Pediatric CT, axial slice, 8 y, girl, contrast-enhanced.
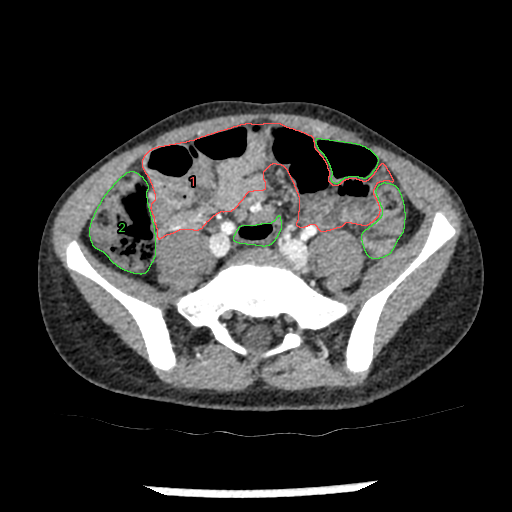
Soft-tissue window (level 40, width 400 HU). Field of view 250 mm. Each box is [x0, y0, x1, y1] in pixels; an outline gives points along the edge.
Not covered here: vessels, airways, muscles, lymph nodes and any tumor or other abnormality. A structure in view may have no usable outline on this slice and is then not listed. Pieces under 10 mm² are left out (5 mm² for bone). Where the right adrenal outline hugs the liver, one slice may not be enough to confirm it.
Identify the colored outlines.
1: small intestine
2: large intestine
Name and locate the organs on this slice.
- Large intestine: outline 129,171 138,173 148,185 146,196 155,233 155,256 148,270 141,274 117,266 92,245 89,236 91,220 102,198 113,184; outline 278,215 280,216 281,220 281,229 277,237 271,244 262,246 239,243 233,240 233,236 239,226 270,223; outline 316,138 351,142 365,146 377,156 377,165 372,173 366,178 349,176 345,177 338,183 334,183 330,179 332,174 330,166 324,155 318,149 315,142; outline 383,182 395,185 401,194 405,212 404,228 389,254 379,258 371,258 364,250 361,234 382,214 382,208 375,190 377,186
- Small intestine: outline 245,123 280,123 311,135 315,148 327,164 328,180 333,185 348,178 365,181 383,163 393,181 380,181 373,190 380,209 378,216 367,225 346,222 326,231 320,231 314,224 297,226 298,194 287,170 273,163 263,172 265,189 249,191 234,209 217,213 198,230 180,229 158,239 150,208 155,194 142,167 144,155 158,146 193,140
- Bones: outline 73,241 79,246 88,263 108,283 126,295 160,310 175,358 173,366 167,370 156,367 149,359 139,326 126,307 101,285 68,266 66,249; outline 244,264 278,267 318,294 343,304 346,311 328,324 312,329 301,327 285,312 252,316 228,309 217,317 217,321 224,325 232,341 245,350 245,353 237,352 219,341 209,326 194,325 178,310 178,302 208,284 223,270; [266, 333, 300, 355]; outline 438,212 446,218 455,233 409,273 387,297 376,324 372,358 369,365 363,371 350,370 347,366 347,348 354,324 363,305 372,296 393,282 419,255
- Skin surface: outline 215,101 305,102 332,108 394,143 447,181 471,219 483,264 479,307 468,330 447,355 405,387 373,403 343,410 291,411 226,411 141,399 100,387 65,362 44,325 37,286 40,243 52,209 78,177 129,139 172,114